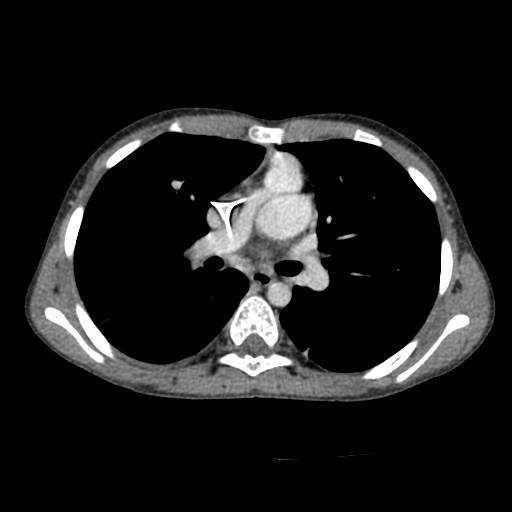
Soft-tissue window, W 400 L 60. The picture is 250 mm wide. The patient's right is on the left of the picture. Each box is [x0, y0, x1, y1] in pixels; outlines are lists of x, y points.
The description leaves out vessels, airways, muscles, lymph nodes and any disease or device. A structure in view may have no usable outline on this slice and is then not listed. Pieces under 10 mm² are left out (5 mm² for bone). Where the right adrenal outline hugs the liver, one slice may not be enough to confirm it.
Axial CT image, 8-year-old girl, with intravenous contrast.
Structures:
Spinal canal: [242, 335, 266, 351]
Right lung: outline 170,132 247,142 262,148 263,156 251,172 209,201 205,211 207,231 181,254 190,272 200,268 205,270 207,260 218,258 221,266 211,271 231,268 240,272 247,281 246,291 221,328 200,349 173,361 157,363 126,353 104,334 105,327 117,315 96,319 90,314 76,281 74,256 86,208 100,181 132,153 with a hole 172,179 186,180 177,194 169,185
Left lung: [276, 262, 299, 275]; outline 328,140 370,144 386,153 431,203 439,230 439,281 423,322 394,353 370,367 355,371 335,371 312,359 310,347 301,349 280,320 280,314 292,300 297,286 323,292 330,285 330,269 323,260 331,255 318,246 320,213 314,177 297,155 282,147 285,144 with a hole 351,231 363,233 348,240 333,239 with a hole 351,271 369,273 373,277 350,276
Esophagus: [249, 268, 279, 285]
Bones: outline 48,307 60,311 87,345 103,358 102,361 99,362 92,358 79,344 78,341 63,326 48,319 45,314 45,310; outline 78,208 81,208 82,210 81,221 77,231 73,249 70,254 67,254 64,249 65,232 72,214; outline 78,307 80,307 86,313 93,324 104,337 108,344 110,354 106,354 100,351 87,335 80,323 76,312 76,309; [106, 140, 139, 166]; [172, 124, 179, 130]; outline 229,354 233,354 242,359 247,355 253,358 262,356 265,359 277,355 286,358 289,360 289,363 265,369 253,376 238,367 224,363 221,359; [230, 296, 277, 345]; [250, 125, 282, 143]; [354, 130, 380, 145]; outline 411,343 415,344 414,348 410,354 396,368 379,378 365,377 374,368; outline 459,314 467,316 469,319 468,323 450,332 442,339 431,354 414,371 405,379 398,381 397,377 422,358 437,341 448,322 454,316; [409, 168, 436, 199]; [440, 241, 452, 292]
Skin surface: outline 181,107 220,108 263,118 317,113 353,114 385,124 413,141 433,160 446,179 489,278 494,316 482,343 463,362 437,377 392,395 362,401 159,397 110,383 55,353 30,326 25,298 50,228 72,180 93,152 117,131 150,114